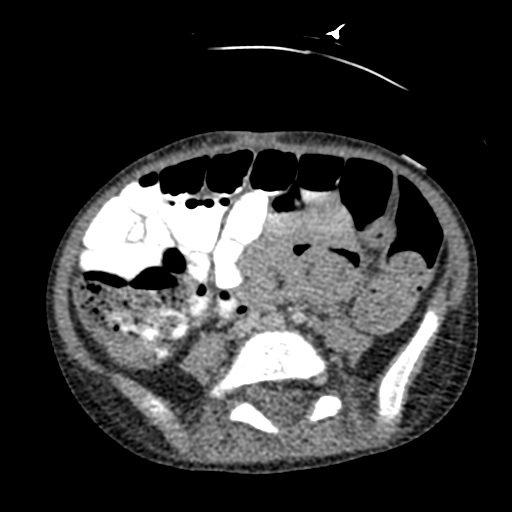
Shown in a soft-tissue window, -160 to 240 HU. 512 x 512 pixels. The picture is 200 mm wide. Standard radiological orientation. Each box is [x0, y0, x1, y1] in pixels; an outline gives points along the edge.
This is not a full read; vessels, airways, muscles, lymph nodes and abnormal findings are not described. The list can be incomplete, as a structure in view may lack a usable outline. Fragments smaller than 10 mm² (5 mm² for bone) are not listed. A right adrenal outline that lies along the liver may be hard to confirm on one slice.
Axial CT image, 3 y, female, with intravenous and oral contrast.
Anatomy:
Small intestine: outline 242,146 359,155 400,170 422,189 443,222 445,244 436,266 429,270 414,257 387,251 384,248 390,228 385,222 380,222 364,233 264,235 253,241 242,259 244,283 229,307 221,307 213,290 194,279 179,245 169,247 160,262 139,270 130,278 97,269 86,271 80,267 80,246 93,219 101,206 130,181 187,156
Large intestine: outline 173,249 179,252 193,282 206,289 213,298 213,312 184,338 164,364 146,370 118,367 92,341 80,320 74,300 74,276 101,274 132,282 142,273 159,268; outline 380,226 386,227 383,241 377,249 380,253 411,260 433,274 419,304 396,330 378,335 358,329 352,321 350,299 320,306 283,297 272,302 258,319 240,319 236,315 235,306 246,289 247,259 259,242 274,238 358,238
Bones: [151, 400, 163, 411]; outline 265,332 297,334 323,362 323,368 308,377 284,377 243,383 227,389 219,389 219,394 216,394 214,389 229,374 242,348 255,335; [230, 404, 275, 431]; [311, 396, 340, 420]; outline 428,312 432,312 435,315 437,318 437,325 418,354 407,376 407,381 403,386 398,411 392,417 383,415 380,412 381,406 379,395 382,381 415,336
Skin surface: outline 210,132 321,132 358,140 412,162 453,203 469,231 477,258 477,347 469,378 459,398 426,432 392,449 325,467 259,475 194,471 156,463 129,451 109,437 80,406 60,370 46,321 48,274 60,240 76,213 113,176 161,148